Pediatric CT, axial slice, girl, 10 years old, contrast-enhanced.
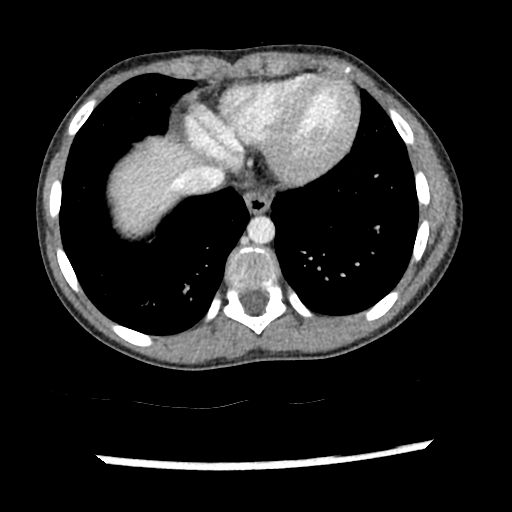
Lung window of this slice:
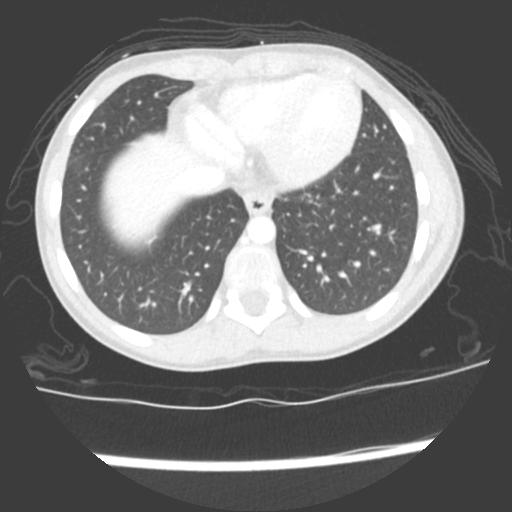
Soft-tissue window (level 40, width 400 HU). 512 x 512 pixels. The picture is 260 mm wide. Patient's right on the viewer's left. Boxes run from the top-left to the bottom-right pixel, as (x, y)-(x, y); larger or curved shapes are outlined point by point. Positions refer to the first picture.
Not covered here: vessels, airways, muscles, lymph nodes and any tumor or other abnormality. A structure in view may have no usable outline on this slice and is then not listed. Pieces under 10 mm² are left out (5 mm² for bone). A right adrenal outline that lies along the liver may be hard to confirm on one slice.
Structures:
| Label | Position |
|---|---|
| Right lung | outline (144, 74) (190, 80) (193, 85) (167, 107) (164, 131) (146, 133) (131, 141) (107, 170) (102, 208) (113, 235) (126, 246) (148, 246) (157, 238) (170, 215) (187, 200) (226, 189) (241, 197) (249, 215) (225, 258) (221, 280) (207, 310) (190, 327) (176, 333) (145, 333) (103, 313) (86, 294) (66, 254) (60, 231) (62, 182) (76, 135) (96, 108) (120, 85); 62.9 cm² |
| Liver | outline (166, 134) (186, 143) (210, 165) (193, 165) (179, 174) (171, 183) (173, 192) (179, 196) (177, 201) (150, 231) (138, 237) (126, 236) (117, 229) (112, 219) (106, 192) (108, 178) (115, 165) (140, 142) (151, 136); 15.7 cm² |
| Heart | outline (314, 70) (331, 72) (351, 81) (359, 96) (360, 113) (345, 155) (327, 171) (301, 186) (280, 189) (273, 194) (263, 190) (241, 192) (224, 171) (169, 128) (172, 106) (193, 90) (242, 77) (275, 77); 44.6 cm² |
| Spinal canal | (243, 292)-(264, 313) |
| Esophagus | (245, 192)-(270, 214); 1.2 cm² |
| Left lung | outline (363, 90) (386, 114) (405, 147) (415, 186) (417, 225) (411, 253) (399, 280) (368, 307) (333, 315) (311, 309) (284, 276) (276, 254) (272, 203) (281, 194) (303, 188) (325, 176) (350, 153) (360, 127); 50.9 cm² |
| Bones | (49, 181)-(61, 216); outline (58, 250) (63, 252) (73, 270) (77, 285) (76, 290) (68, 283) (60, 269) (57, 260); (69, 101)-(93, 134); outline (114, 326) (121, 326) (139, 332) (147, 336) (150, 340) (150, 343) (145, 346) (130, 343) (120, 337) (114, 331); (208, 300)-(219, 318); outline (269, 280) (271, 280) (272, 286) (277, 287) (280, 290) (281, 302) (285, 309) (259, 333) (256, 333) (250, 327) (226, 315) (224, 312) (224, 308) (229, 303) (228, 293) (232, 290) (236, 292) (237, 298) (245, 314) (251, 317) (263, 315) (266, 312) (266, 307) (270, 299) (270, 293) (264, 282) (267, 282); (240, 248)-(263, 253); (290, 294)-(310, 316); outline (393, 292) (397, 294) (397, 297) (390, 308) (383, 315) (375, 319) (369, 320) (366, 315) (367, 313) (378, 302); (391, 110)-(413, 143); (414, 221)-(428, 259); (416, 172)-(429, 203) |
| Skin surface | outline (275, 44) (328, 46) (355, 56) (390, 84) (428, 123) (451, 161) (461, 194) (461, 230) (449, 265) (427, 297) (400, 324) (365, 345) (331, 357) (260, 361) (213, 369) (173, 369) (146, 363) (110, 347) (86, 330) (68, 311) (44, 266) (37, 229) (37, 191) (44, 158) (56, 131) (89, 86) (108, 69) (129, 58) (175, 50) (234, 49) |